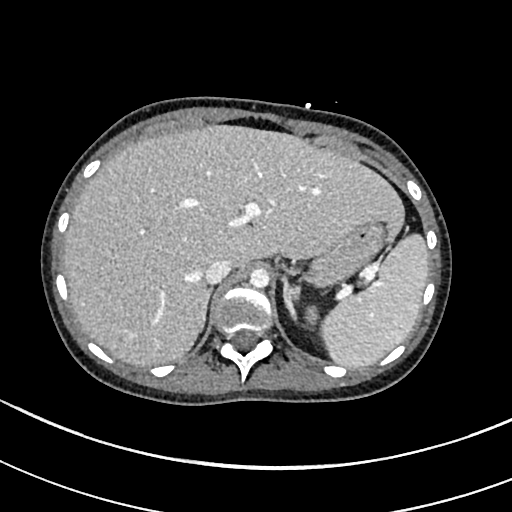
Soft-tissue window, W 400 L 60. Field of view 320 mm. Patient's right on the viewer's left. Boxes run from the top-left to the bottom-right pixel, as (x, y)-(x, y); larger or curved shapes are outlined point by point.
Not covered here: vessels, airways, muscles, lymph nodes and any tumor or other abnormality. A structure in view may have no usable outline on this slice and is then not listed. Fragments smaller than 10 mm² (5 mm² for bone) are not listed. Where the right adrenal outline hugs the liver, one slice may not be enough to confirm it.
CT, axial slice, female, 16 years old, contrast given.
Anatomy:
Spinal canal: (232, 328)-(256, 350). The liver is at outline (216, 125) (290, 134) (362, 164) (396, 192) (404, 209) (403, 223) (398, 233) (390, 238) (383, 221) (367, 222) (329, 249) (306, 258) (274, 254) (250, 259) (235, 267) (225, 257) (212, 261) (204, 270) (206, 289) (199, 308) (196, 336) (187, 352) (174, 361) (155, 366) (126, 362) (107, 352) (86, 334) (70, 303) (64, 250) (74, 206) (95, 172) (126, 146) (162, 134). Spleen at outline (412, 233) (418, 233) (424, 240) (427, 275) (411, 328) (396, 347) (367, 365) (348, 368) (338, 364) (329, 356) (322, 341) (319, 331) (321, 320) (342, 300) (371, 285) (379, 276) (384, 258) (400, 240). Stomach: outline (375, 222) (384, 226) (383, 243) (375, 256) (362, 268) (346, 279) (324, 287) (313, 285) (306, 279) (308, 267) (313, 259) (330, 251) (354, 232). Right adrenal gland: (199, 288)-(212, 331). Left adrenal gland: outline (283, 275) (286, 276) (290, 285) (300, 286) (298, 299) (294, 299) (292, 301) (297, 316) (295, 322) (292, 319) (283, 299) (284, 283) (279, 278). Left kidney: (303, 305)-(318, 325). Skeleton at (56, 275)-(66, 299); (58, 213)-(68, 231); (83, 161)-(99, 177); (88, 343)-(112, 362); (151, 365)-(173, 376); outline (264, 340) (268, 340) (271, 344) (271, 351) (266, 356) (255, 361) (250, 366) (245, 378) (242, 381) (239, 366) (233, 360) (222, 355) (222, 347) (226, 344) (229, 344) (236, 352) (244, 357) (252, 351) (260, 342); outline (235, 288) (253, 289) (264, 295) (269, 302) (270, 312) (267, 313) (263, 308) (261, 308) (262, 307) (260, 305) (255, 305) (244, 297) (239, 296) (227, 299) (225, 295) (230, 290); (225, 323)-(260, 332); (324, 366)-(345, 377); (381, 346)-(404, 365); (408, 181)-(421, 199); (423, 284)-(434, 304); (427, 231)-(436, 248). The outer skin contour is at outline (186, 96) (248, 98) (343, 114) (380, 130) (409, 157) (433, 193) (443, 216) (451, 245) (451, 282) (439, 326) (423, 356) (404, 377) (386, 389) (348, 401) (288, 403) (239, 400) (213, 405) (173, 405) (109, 387) (93, 377) (72, 356) (54, 324) (40, 273) (42, 235) (58, 189) (78, 159) (121, 118) (148, 104).